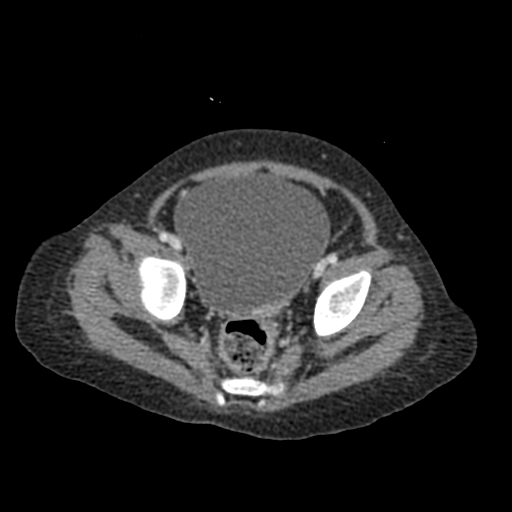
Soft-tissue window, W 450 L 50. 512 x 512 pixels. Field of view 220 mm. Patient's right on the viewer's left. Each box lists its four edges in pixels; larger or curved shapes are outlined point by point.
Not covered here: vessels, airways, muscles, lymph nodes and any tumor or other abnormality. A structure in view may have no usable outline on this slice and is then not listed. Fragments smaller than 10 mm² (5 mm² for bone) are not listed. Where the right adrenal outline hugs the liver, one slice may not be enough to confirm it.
Pediatric CT, axial slice, female under 2 years old, with intravenous contrast.
On this slice:
Urinary bladder: outline (238, 177) (290, 182) (318, 201) (329, 222) (323, 251) (292, 298) (254, 305) (249, 314) (233, 313) (210, 302) (174, 223) (175, 209) (190, 191) (215, 179); about 29.3 cm² on this slice
Rectum: outline (232, 317) (260, 317) (266, 322) (275, 341) (275, 351) (270, 362) (263, 370) (256, 373) (238, 373) (232, 370) (223, 360) (219, 348) (219, 332) (224, 321); about 5.0 cm² on this slice
Uterus and cervix: left=252, top=304, right=284, bottom=314
Skeleton: outline (147, 257) (175, 262) (182, 268) (185, 280) (183, 302) (179, 311) (169, 319) (157, 317) (146, 308) (142, 301) (141, 294) (144, 287) (139, 268) (142, 261); outline (245, 378) (252, 379) (260, 384) (264, 384) (268, 388) (275, 389) (277, 391) (275, 393) (271, 390) (266, 390) (257, 395) (247, 393) (233, 393) (227, 391) (222, 385) (223, 382) (226, 380); outline (361, 271) (366, 271) (370, 276) (370, 280) (367, 293) (357, 314) (341, 329) (327, 335) (318, 334) (314, 324) (314, 313) (318, 298) (322, 292) (332, 282)
Outer skin contour: outline (240, 128) (288, 130) (320, 138) (352, 155) (374, 175) (425, 247) (449, 293) (473, 324) (475, 351) (459, 374) (408, 407) (367, 425) (302, 439) (267, 439) (179, 421) (142, 409) (50, 370) (26, 349) (16, 329) (16, 300) (24, 269) (37, 248) (51, 236) (88, 216) (173, 151) (203, 136)